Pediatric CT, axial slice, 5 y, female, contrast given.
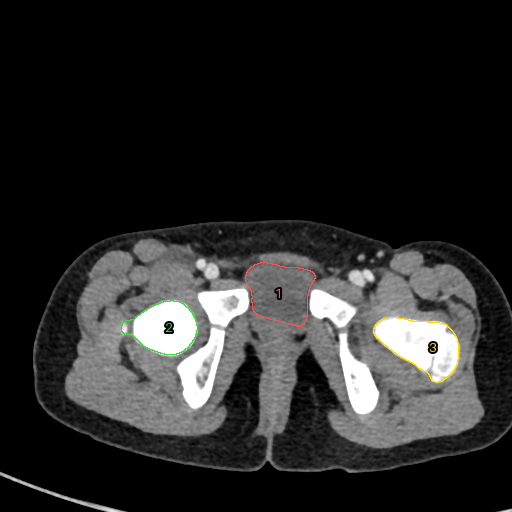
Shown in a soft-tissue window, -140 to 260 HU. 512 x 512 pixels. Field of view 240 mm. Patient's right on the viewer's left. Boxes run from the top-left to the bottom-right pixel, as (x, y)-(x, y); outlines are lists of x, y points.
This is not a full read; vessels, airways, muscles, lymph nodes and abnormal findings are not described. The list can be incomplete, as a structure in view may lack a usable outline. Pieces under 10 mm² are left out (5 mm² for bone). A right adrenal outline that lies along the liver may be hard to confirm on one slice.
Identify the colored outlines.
1: urinary bladder
2: right proximal femur
3: left proximal femur
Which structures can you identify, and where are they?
| Label | Position |
|---|---|
| Right proximal femur | outline (170, 300) (179, 301) (188, 307) (196, 321) (195, 337) (183, 351) (176, 354) (160, 353) (143, 346) (132, 335) (124, 334) (121, 331) (123, 321) (133, 319) (155, 304) |
| Urinary bladder | outline (260, 262) (303, 268) (314, 273) (315, 278) (307, 296) (307, 316) (302, 325) (296, 326) (270, 319) (257, 315) (253, 311) (251, 291) (245, 281) (245, 275) (251, 266) |
| Left proximal femur | outline (387, 317) (446, 324) (453, 331) (458, 342) (458, 359) (454, 370) (442, 381) (435, 382) (425, 371) (389, 349) (373, 333) (375, 324) |
| Other bones | outline (213, 327) (224, 331) (222, 351) (208, 398) (199, 407) (193, 408) (183, 396) (183, 386) (177, 367) (183, 360) (208, 342) (210, 331); outline (239, 288) (243, 288) (247, 292) (247, 308) (242, 313) (231, 318) (225, 326) (213, 324) (210, 321) (206, 311) (202, 307) (198, 299) (198, 294) (201, 292) (223, 291); outline (315, 289) (324, 291) (345, 302) (355, 310) (353, 315) (345, 325) (339, 327) (330, 318) (326, 316) (318, 318) (311, 312) (310, 297) (312, 291); outline (343, 333) (346, 335) (347, 348) (350, 354) (357, 361) (365, 364) (378, 391) (375, 406) (371, 411) (365, 414) (360, 414) (354, 410) (348, 396) (340, 359) (340, 334) |
| Outer skin contour | outline (267, 219) (315, 221) (395, 244) (441, 241) (458, 246) (476, 257) (510, 296) (510, 433) (470, 453) (386, 471) (298, 473) (268, 469) (237, 474) (179, 467) (115, 451) (64, 426) (44, 410) (34, 388) (34, 338) (51, 291) (82, 252) (101, 240) (127, 232) (208, 221) |